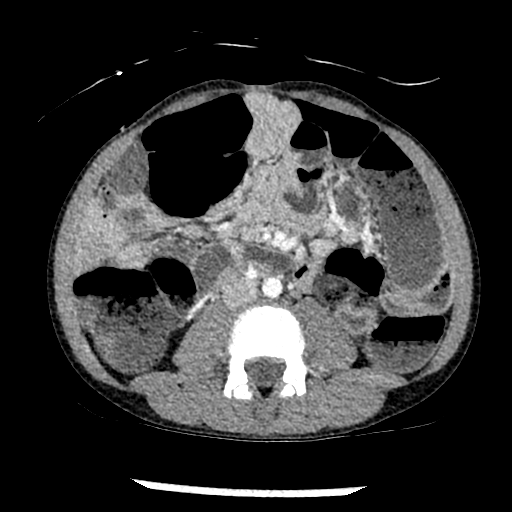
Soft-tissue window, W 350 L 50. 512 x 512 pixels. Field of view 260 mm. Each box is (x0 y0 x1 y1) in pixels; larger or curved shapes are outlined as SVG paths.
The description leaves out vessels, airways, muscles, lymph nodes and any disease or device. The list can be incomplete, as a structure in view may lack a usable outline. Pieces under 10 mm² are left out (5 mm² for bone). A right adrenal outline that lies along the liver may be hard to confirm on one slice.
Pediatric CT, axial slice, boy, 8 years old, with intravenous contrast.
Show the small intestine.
Outline M250 92L272 94L281 99L291 96L304 98L356 114L382 127L400 145L427 180L443 224L454 281L453 296L446 309L397 313L383 306L387 272L374 208L355 176L329 163L324 167L323 189L326 210L338 232L333 236L337 244L323 256L309 294L297 287L291 273H275L248 263L215 289L200 296L201 286L193 268L183 259L167 253H155L141 267L99 262L73 270V247L84 209L103 184L118 198L143 194L163 215L182 221L159 233L161 237L180 236L200 248L213 240L234 238L279 248L299 257L310 255L308 238L302 233L269 223L234 222L236 212L250 190L254 171L260 164L247 149L257 123L247 96Z; (334 186 362 224); (334 306 376 335); 95.0 cm².
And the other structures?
Gallbladder: (108 141 146 197); 4.2 cm²
Large intestine: outline M155 256L175 258L186 264L198 283L197 298L190 313L169 332L160 359L143 371L127 374L108 364L95 349L78 319L71 283L78 274L97 265L143 269Z; outline M226 92L240 93L254 118L245 144L249 160L245 175L231 194L212 205L205 215L187 219L167 215L155 205L148 192V158L140 138L142 128L155 118Z; outline M343 246H354L372 253L382 263L384 278L376 306L357 307L343 304L330 307L315 296L313 285L324 258L332 250Z; outline M388 313L399 315L437 313L446 317L445 329L434 352L422 366L413 371L400 373L381 369L373 365L365 354L364 343L368 333Z; 73.3 cm²
Bones: outline M263 306L284 309L297 322L303 340L301 359L305 367V390L301 394L283 395L285 361L280 357L257 355L243 364L250 396H228L224 389L230 373V345L235 323L248 310Z
Skin surface: outline M208 81L239 84L310 81L333 86L354 96L380 117L411 135L445 172L461 200L475 239L480 298L475 328L461 361L448 379L427 398L376 425L339 437L310 441H241L179 433L151 425L107 400L71 365L54 330L47 296L48 252L60 208L88 160L121 127L170 95Z